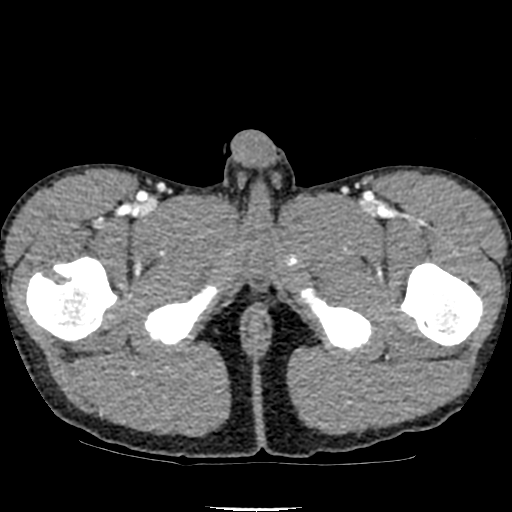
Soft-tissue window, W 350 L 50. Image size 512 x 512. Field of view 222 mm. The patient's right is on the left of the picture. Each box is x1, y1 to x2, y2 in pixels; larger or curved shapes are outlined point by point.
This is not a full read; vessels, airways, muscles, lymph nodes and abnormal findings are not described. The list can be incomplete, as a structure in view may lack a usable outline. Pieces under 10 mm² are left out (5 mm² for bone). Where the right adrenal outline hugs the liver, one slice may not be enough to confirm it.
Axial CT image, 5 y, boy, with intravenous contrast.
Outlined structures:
The right proximal femur is at outline [83, 256, 94, 258, 102, 264, 116, 300, 105, 311, 102, 323, 95, 331, 79, 340, 68, 341, 56, 337, 33, 319, 26, 304, 26, 288, 37, 272, 62, 285, 71, 279, 56, 272, 54, 265]. The left proximal femur is at outline [424, 262, 430, 262, 461, 280, 480, 299, 479, 321, 460, 343, 443, 345, 431, 340, 418, 329, 416, 322, 401, 307, 411, 271]. The other bones are at outline [208, 286, 214, 287, 216, 292, 198, 315, 185, 337, 175, 343, 167, 344, 158, 338, 154, 339, 150, 335, 145, 327, 145, 322, 150, 313, 168, 304, 187, 302]; outline [308, 288, 311, 289, 314, 297, 323, 301, 328, 306, 344, 307, 364, 317, 369, 322, 371, 331, 367, 341, 350, 349, 334, 345, 329, 340, 319, 317, 312, 309, 310, 303, 302, 296, 302, 291]. Outer skin contour at outline [249, 131, 263, 134, 274, 142, 297, 176, 305, 182, 322, 183, 386, 166, 438, 168, 474, 183, 510, 221, 511, 272, 507, 299, 510, 304, 481, 375, 463, 403, 447, 419, 431, 428, 347, 453, 306, 458, 257, 455, 192, 459, 153, 455, 107, 443, 65, 421, 46, 401, 24, 363, 1, 304, 4, 300, 0, 272, 1, 220, 31, 186, 56, 171, 72, 166, 119, 164, 183, 183, 209, 182, 221, 171, 231, 141].